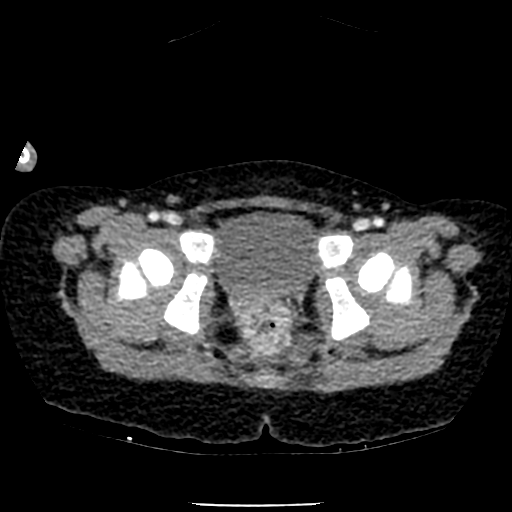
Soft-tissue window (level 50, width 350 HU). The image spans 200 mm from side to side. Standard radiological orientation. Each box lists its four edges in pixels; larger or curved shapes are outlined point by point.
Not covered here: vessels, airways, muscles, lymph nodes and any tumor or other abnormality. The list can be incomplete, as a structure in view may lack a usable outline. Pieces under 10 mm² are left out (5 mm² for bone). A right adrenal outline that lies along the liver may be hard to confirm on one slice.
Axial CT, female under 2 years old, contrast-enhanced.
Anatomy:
| Label | Position |
|---|---|
| Right femoral head | left=119, top=261, right=147, bottom=299; left=138, top=248, right=173, bottom=286 |
| Urinary bladder | outline (254, 214) (289, 215) (310, 225) (315, 236) (315, 256) (306, 284) (282, 295) (245, 297) (231, 293) (219, 282) (216, 273) (219, 226) (231, 218) |
| Rectum | outline (255, 298) (279, 299) (291, 313) (291, 343) (285, 351) (278, 355) (264, 356) (256, 353) (245, 343) (239, 332) (239, 315) |
| Left femoral head | left=357, top=252, right=393, bottom=292; left=385, top=266, right=410, bottom=304 |
| Other bones | outline (191, 273) (194, 273) (199, 277) (203, 275) (207, 280) (199, 297) (199, 327) (194, 333) (184, 331) (172, 325) (164, 318) (168, 304) (182, 288) (185, 279); left=180, top=232, right=213, bottom=262; left=318, top=235, right=353, bottom=267; outline (335, 277) (339, 277) (345, 282) (354, 301) (369, 317) (369, 323) (367, 325) (341, 339) (335, 339) (332, 336) (333, 304) (330, 294) (326, 288) (326, 281) |
| Outer skin contour | outline (267, 159) (320, 166) (411, 200) (479, 199) (510, 213) (511, 271) (507, 298) (510, 307) (483, 371) (457, 412) (435, 430) (362, 444) (303, 447) (259, 439) (235, 445) (213, 445) (172, 440) (121, 427) (71, 413) (50, 402) (28, 371) (1, 307) (4, 302) (0, 271) (1, 217) (25, 194) (41, 186) (137, 187) (192, 170) |